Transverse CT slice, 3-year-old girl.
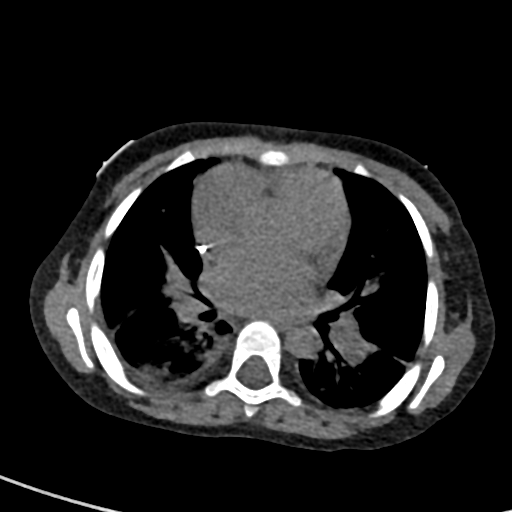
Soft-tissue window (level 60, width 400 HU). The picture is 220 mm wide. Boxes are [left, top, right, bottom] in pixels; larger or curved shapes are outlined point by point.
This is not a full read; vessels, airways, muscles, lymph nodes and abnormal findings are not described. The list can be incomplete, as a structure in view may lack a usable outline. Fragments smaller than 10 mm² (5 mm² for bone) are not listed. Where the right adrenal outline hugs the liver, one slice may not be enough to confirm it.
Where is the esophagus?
At [276, 322, 290, 334].
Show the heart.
Outline 234,161 258,171 314,166 331,173 340,185 350,217 347,238 340,258 323,286 317,310 302,324 230,313 198,287 204,263 191,220 193,189 202,174.
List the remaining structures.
Spinal canal: [242, 358, 268, 387]
Right lung: outline 197,160 212,162 196,172 189,195 191,247 197,251 200,271 193,277 188,276 173,253 161,243 157,245 163,262 163,275 155,289 167,301 165,308 173,313 174,322 167,335 160,335 150,342 151,347 145,355 130,360 118,345 117,334 133,316 147,310 139,300 122,306 116,321 107,319 102,304 102,279 110,244 128,211 153,183
Left lung: outline 341,172 376,182 407,211 419,237 425,263 425,307 417,346 410,359 392,353 389,355 401,367 401,374 386,391 364,405 355,400 351,404 343,400 337,402 325,385 312,390 300,370 303,361 311,366 312,376 319,364 327,365 337,390 343,371 348,368 369,380 375,388 376,384 365,374 363,365 384,351 364,336 356,312 382,288 382,279 388,269 367,276 345,292 330,284 346,253 354,226 348,184
Bones: outline 72,308 74,308 78,313 79,326 83,338 83,344 85,352 92,363 91,367 89,367 84,361 79,349 76,335 68,323 66,317 68,311; [86, 250, 103, 308]; outline 93,326 97,327 109,342 122,368 125,379 131,385 138,389 141,393 131,391 123,387 107,373 94,348 91,336; outline 138,189 139,192 137,196 118,224 108,235 106,235 106,228 108,222 116,209 132,192; [168, 152, 193, 169]; outline 253,322 264,322 275,332 279,341 277,383 291,397 297,398 299,404 295,405 282,397 272,397 256,403 258,409 252,415 247,415 244,412 245,402 232,391 221,389 213,395 206,392 208,387 221,382 229,375 238,337 243,329 with a hole 251,354 259,354 264,358 274,380 270,385 259,390 250,390 235,378 235,372; [262, 151, 286, 164]; outline 415,366 419,367 418,375 415,383 407,395 393,409 384,414 377,415 378,411 382,407 381,402 385,396 404,375; outline 401,195 415,207 421,216 427,228 431,242 431,255 428,255 414,220 407,207 400,198; outline 437,356 441,356 443,359 443,369 440,374 430,384 419,403 414,408 410,407 410,404 425,383 432,364; [425, 282, 438, 343]
Skin surface: outline 191,121 268,124 360,136 406,153 438,179 455,203 475,246 494,320 494,339 487,363 472,388 451,412 422,433 388,447 315,451 247,438 188,435 135,423 97,409 63,380 42,349 32,323 29,296 35,273 80,208 99,170 110,156 138,137